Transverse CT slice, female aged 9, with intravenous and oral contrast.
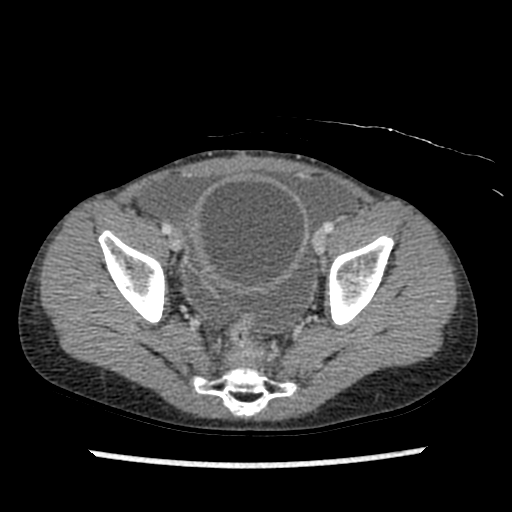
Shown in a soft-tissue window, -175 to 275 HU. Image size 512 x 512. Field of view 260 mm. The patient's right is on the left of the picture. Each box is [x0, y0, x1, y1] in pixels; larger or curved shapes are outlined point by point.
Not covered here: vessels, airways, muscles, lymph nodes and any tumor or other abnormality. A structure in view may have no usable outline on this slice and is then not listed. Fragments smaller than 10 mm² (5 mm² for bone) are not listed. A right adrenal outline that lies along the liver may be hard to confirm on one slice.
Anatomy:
| Label | Position |
|---|---|
| Bladder | outline 241,174 264,175 286,186 299,199 308,219 307,238 295,267 279,284 260,292 240,291 216,281 204,267 196,247 193,214 201,195 216,182 |
| Rectum | [226, 313, 263, 366] |
| Bone | outline 106,230 127,246 153,258 160,265 164,276 164,302 161,317 156,322 151,322 143,317 115,284 98,240; outline 237,369 249,369 255,371 259,376 266,378 262,381 262,385 269,394 285,392 286,389 280,384 287,382 294,384 295,389 290,395 277,396 269,399 259,411 251,415 238,415 224,404 224,401 220,396 209,393 199,393 195,388 194,379 199,377 205,380 205,382 199,386 201,389 206,391 222,391 228,384 228,381 224,378 223,379 223,377 with a hole 235,383 254,384 255,387 252,390 255,392 262,391 264,395 254,402 239,402 227,393 230,389 233,391 246,390 244,388 235,388 233,386; outline 380,236 390,238 393,244 378,286 368,303 353,318 344,324 337,324 332,319 329,303 329,275 332,264 338,256 366,246 |
| Body surface (skin) | outline 213,149 263,149 309,156 406,201 424,214 455,250 473,295 477,337 465,366 438,389 406,407 334,425 294,431 219,431 173,425 98,403 43,378 22,348 18,313 26,278 48,234 65,214 83,200 174,160 |